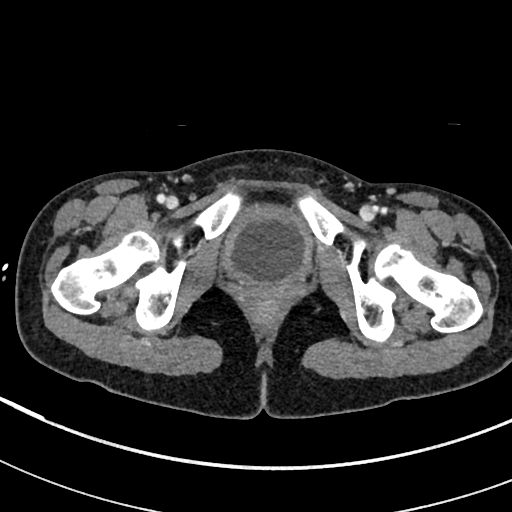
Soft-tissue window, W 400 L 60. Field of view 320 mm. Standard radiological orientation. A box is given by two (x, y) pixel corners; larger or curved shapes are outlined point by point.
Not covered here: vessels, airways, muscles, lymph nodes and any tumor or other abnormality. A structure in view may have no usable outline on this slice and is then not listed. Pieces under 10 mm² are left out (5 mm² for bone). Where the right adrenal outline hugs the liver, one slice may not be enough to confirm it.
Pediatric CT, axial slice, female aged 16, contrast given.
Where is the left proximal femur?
Outline (394, 244) (409, 250) (422, 265) (455, 276) (471, 286) (482, 307) (479, 318) (469, 327) (459, 331) (442, 332) (435, 329) (431, 324) (435, 312) (429, 306) (410, 296) (391, 275) (382, 279) (376, 275) (374, 266) (378, 254).
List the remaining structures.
- Right proximal femur: outline (135, 230) (148, 233) (156, 241) (159, 255) (154, 261) (144, 261) (121, 283) (96, 292) (93, 299) (100, 305) (91, 313) (74, 313) (59, 304) (51, 291) (51, 285) (63, 268) (78, 260) (108, 252)
- Urinary bladder: outline (254, 203) (287, 206) (297, 211) (305, 221) (312, 238) (312, 263) (309, 273) (300, 281) (283, 285) (254, 285) (234, 281) (224, 272) (221, 258) (228, 230) (237, 214)
- Rectum: outline (259, 300) (272, 300) (279, 304) (279, 313) (276, 319) (272, 324) (267, 327) (257, 324) (253, 320) (251, 315) (251, 307) (253, 303)
- Other bones: outline (181, 261) (185, 263) (185, 266) (178, 287) (174, 310) (169, 321) (159, 328) (144, 329) (136, 319) (136, 308) (139, 301) (139, 290) (136, 287) (136, 282) (149, 275) (158, 267) (162, 267) (166, 272) (171, 273); (175, 234)-(183, 242); outline (228, 193) (239, 198) (238, 209) (226, 228) (220, 234) (213, 238) (207, 239) (202, 226) (196, 223) (195, 221) (202, 212); outline (308, 197) (311, 197) (325, 208) (336, 218) (343, 227) (341, 231) (335, 234) (330, 245) (322, 242) (315, 235) (299, 206) (300, 200); outline (359, 241) (365, 244) (357, 263) (357, 270) (361, 280) (366, 284) (373, 278) (395, 295) (391, 304) (394, 320) (393, 329) (383, 341) (366, 337) (359, 328) (357, 320) (353, 288) (346, 266) (352, 262) (354, 245)
- Outer skin contour: outline (258, 148) (312, 156) (371, 182) (411, 182) (432, 186) (456, 194) (480, 208) (511, 242) (510, 365) (478, 383) (450, 393) (401, 400) (369, 411) (312, 419) (277, 419) (263, 414) (247, 419) (220, 419) (150, 405) (70, 379) (45, 367) (26, 350) (18, 334) (14, 313) (16, 263) (28, 229) (55, 196) (101, 174) (124, 170) (166, 171) (219, 154)